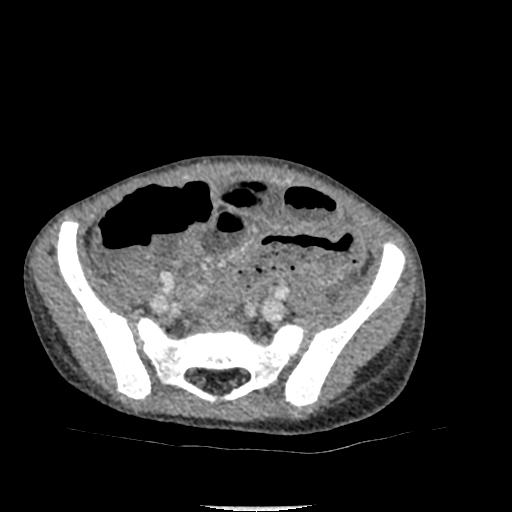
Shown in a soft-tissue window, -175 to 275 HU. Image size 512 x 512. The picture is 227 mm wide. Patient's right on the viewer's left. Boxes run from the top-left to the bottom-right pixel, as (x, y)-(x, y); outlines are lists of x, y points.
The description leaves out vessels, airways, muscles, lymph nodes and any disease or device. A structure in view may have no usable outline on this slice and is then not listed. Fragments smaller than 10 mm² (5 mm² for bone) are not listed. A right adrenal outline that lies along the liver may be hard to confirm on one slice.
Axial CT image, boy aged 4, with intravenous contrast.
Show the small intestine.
Outline (236, 175) (303, 184) (323, 190) (339, 202) (343, 221) (323, 230) (276, 229) (262, 233) (229, 274) (229, 286) (237, 303) (221, 315) (199, 316) (188, 311) (177, 299) (176, 270) (195, 231) (208, 226) (216, 213) (215, 181).
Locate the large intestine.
Outline (188, 178) (211, 180) (215, 210) (207, 225) (197, 227) (191, 233) (180, 259) (173, 265) (158, 265) (142, 273) (108, 274) (100, 270) (89, 252) (92, 231) (100, 214) (135, 186); outline (342, 226) (351, 226) (361, 234) (366, 257) (359, 267) (340, 281) (328, 284) (307, 271) (301, 271) (277, 277) (250, 295) (240, 296) (233, 291) (231, 275) (234, 269) (263, 235) (288, 231) (325, 232).
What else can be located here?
Skeleton: outline (67, 221) (76, 222) (78, 225) (76, 251) (88, 285) (111, 312) (126, 320) (131, 330) (136, 352) (150, 382) (150, 391) (143, 398) (136, 399) (118, 390) (114, 371) (102, 343) (60, 271) (57, 242) (60, 228); outline (142, 318) (151, 320) (173, 340) (199, 333) (231, 331) (265, 347) (286, 325) (300, 327) (303, 336) (296, 352) (289, 356) (272, 382) (235, 399) (224, 397) (251, 379) (247, 369) (238, 366) (194, 366) (186, 369) (184, 380) (215, 398) (210, 401) (160, 378) (143, 349) (144, 342) (138, 333) (137, 324); outline (389, 242) (404, 256) (403, 267) (394, 288) (343, 346) (329, 369) (316, 400) (301, 406) (286, 400) (286, 382) (314, 336) (341, 323) (358, 308) (378, 273) (384, 244)
Outer skin contour: outline (213, 155) (266, 156) (310, 168) (382, 211) (402, 228) (413, 243) (421, 263) (425, 289) (423, 334) (405, 385) (377, 412) (326, 431) (291, 436) (186, 427) (143, 419) (110, 408) (71, 385) (50, 361) (32, 322) (24, 287) (26, 257) (38, 233) (59, 212) (93, 194) (168, 164)